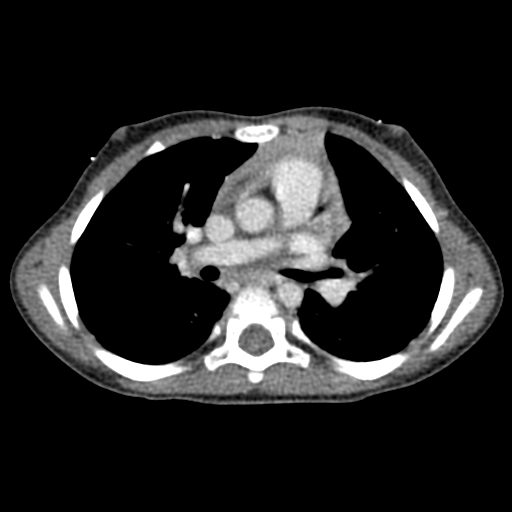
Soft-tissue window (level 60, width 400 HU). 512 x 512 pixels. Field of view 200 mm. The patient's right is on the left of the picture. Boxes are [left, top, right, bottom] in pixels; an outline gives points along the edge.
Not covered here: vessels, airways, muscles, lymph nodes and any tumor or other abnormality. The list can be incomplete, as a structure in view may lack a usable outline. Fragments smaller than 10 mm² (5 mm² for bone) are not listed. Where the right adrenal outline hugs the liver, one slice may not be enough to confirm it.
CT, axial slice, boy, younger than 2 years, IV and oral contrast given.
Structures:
| Label | Position |
|---|---|
| Right lung | outline 196,138 229,138 255,145 254,151 223,177 200,225 185,223 181,206 169,221 181,241 173,249 168,263 177,269 181,277 190,280 200,279 201,271 208,266 215,268 217,276 211,282 228,299 206,338 189,352 163,363 134,361 105,347 84,322 72,284 72,258 78,241 103,200 140,162 |
| Thymus | outline 317,131 323,132 322,138 325,153 330,162 328,171 310,157 299,154 281,155 248,173 226,196 216,200 225,180 255,154 259,145 282,136 |
| Esophagus | [234, 269, 266, 283] |
| Spinal canal | [239, 324, 273, 355] |
| Left lung | outline 329,135 344,138 365,150 393,178 429,227 441,254 439,288 426,322 404,346 378,359 356,360 329,351 305,332 299,314 308,291 317,294 329,307 338,308 360,283 374,273 375,268 374,265 355,271 346,257 334,253 337,243 353,221 326,149 |
| Bones | [39, 286, 62, 325]; outline 63,266 66,268 69,274 71,288 77,309 77,326 75,326 68,317 61,300 59,290 59,272; outline 100,192 102,192 100,201 80,235 72,242 72,229 78,216 88,202; outline 96,350 103,350 120,358 138,364 150,366 164,366 172,364 182,369 177,373 161,377 155,380 135,380 117,372 105,364 96,355; outline 249,288 254,291 258,288 269,297 276,310 272,317 279,317 284,322 285,340 308,356 305,367 299,363 278,361 264,368 260,372 261,379 256,382 251,381 248,376 251,370 238,363 227,362 214,369 207,367 205,358 225,343 228,321 231,317 238,316 233,312 233,306 241,293 with a hole 253,322 267,328 274,340 274,346 260,356 246,353 237,344 240,332; [236, 125, 277, 142]; [292, 321, 308, 342]; outline 395,355 401,355 406,357 395,368 373,379 360,379 340,371 338,369 339,365 335,360 336,359 356,363 372,362; outline 405,179 418,190 431,208 438,225 437,231 435,231 431,227 407,191 404,185; outline 449,268 453,271 454,276 453,290 450,302 445,313 437,325 430,331 432,325 432,312 438,298 444,273; outline 476,288 479,288 481,290 481,294 474,306 454,327 444,342 435,349 431,349 432,344 447,326 463,299 469,292 |
| Skin surface | outline 309,106 347,110 393,124 408,133 427,155 458,205 489,246 502,279 502,301 489,328 464,354 417,383 356,401 218,405 147,399 111,391 79,375 36,337 14,302 10,282 12,266 29,237 61,204 92,158 115,132 130,124 181,111 261,114 |